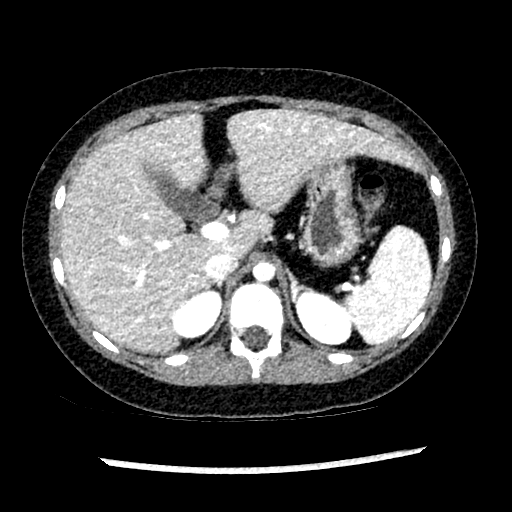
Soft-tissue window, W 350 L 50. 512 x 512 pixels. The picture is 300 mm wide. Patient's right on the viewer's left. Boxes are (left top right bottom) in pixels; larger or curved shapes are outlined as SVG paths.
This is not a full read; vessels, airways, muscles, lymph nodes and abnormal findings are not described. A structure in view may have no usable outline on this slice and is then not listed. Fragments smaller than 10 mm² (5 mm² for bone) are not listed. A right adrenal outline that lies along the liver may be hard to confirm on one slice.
Pediatric CT, axial slice, 9 y, girl, with intravenous contrast.
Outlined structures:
Liver: outline M254 109L316 115L369 130L407 152L423 175L362 153L323 161L309 171L279 211L268 215L274 220L271 230L244 257L239 259L228 253H219L205 260L203 286L182 300L171 313L169 326L179 338L173 349L147 353L114 341L85 314L66 271L62 214L76 174L95 151L123 134L175 116L199 113L202 115V147L208 162L207 175L202 183L187 185L169 164L152 158L142 160L141 172L148 189L182 220L188 233L221 240L233 231L240 213L252 209L240 190L238 158L227 134V123L234 114Z
Gallbladder: outline M145 160L160 162L170 167L181 183L199 191L218 204V213L212 217L194 220L182 217L170 210L146 182L143 173V163Z
Right kidney: outline M208 290L215 291L220 297L219 313L213 324L206 331L195 337H185L175 331L172 328L171 322L176 308L196 294Z
Duodenum: (206 186 223 197)
Right adrenal gland: (206 280 221 289)
Stomach: outline M229 162L233 163L234 166L229 185L225 187L216 185L213 181L214 172L221 165Z; outline M337 158L344 159L350 171L352 201L359 223L360 241L355 254L348 261L338 266L326 267L313 261L304 242L310 208L307 178L314 169Z
Spinal canal: outline M251 325H259L265 330L266 340L259 347L249 346L245 342V329Z
Left adrenal gland: outline M285 268H288L301 284L312 289H301L298 292L294 303L291 300L290 280Z
Left kidney: outline M304 292L323 294L337 302L346 311L350 319L351 330L345 340L335 344H327L316 340L307 332L297 312L298 298Z
Spleen: outline M398 225L413 230L421 237L429 258L431 284L423 304L401 330L381 343L370 344L358 332L341 300L356 294L367 281L370 261L389 231Z
Large intestine: outline M369 171H376L381 173L386 180L388 189L383 202L375 209L370 219L366 220L364 216L365 210L358 198V180L364 173Z
Bones: (53 258 64 283); (55 186 65 208); (93 331 118 352); (165 354 188 366); outline M257 283L266 286L279 299L282 315L280 327L281 350L275 356L265 357L259 367V376L253 377L252 367L247 358L233 353L231 349L232 337L235 333L245 348L257 353L268 346L272 335L266 328L257 324L243 327L241 331L232 326L230 308L232 297L239 288Z; (328 353 352 364); (402 312 424 337); (430 176 441 195); (441 237 450 260)
Skin surface: outline M218 66L324 70L370 83L415 112L444 143L465 177L477 227L475 268L465 302L431 356L402 384L374 401L259 421L164 417L128 405L88 380L58 348L34 307L24 274L22 225L32 184L55 144L91 108L134 82L167 72Z